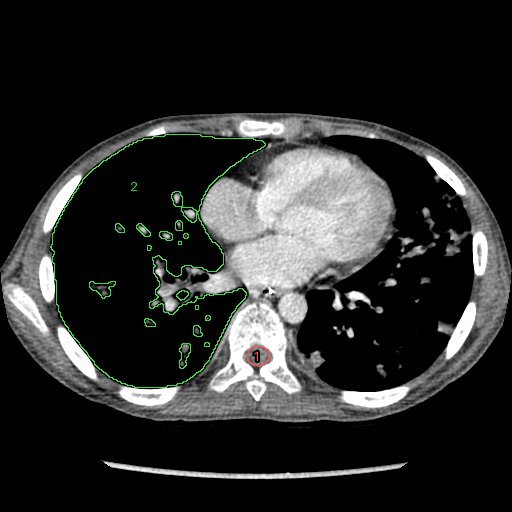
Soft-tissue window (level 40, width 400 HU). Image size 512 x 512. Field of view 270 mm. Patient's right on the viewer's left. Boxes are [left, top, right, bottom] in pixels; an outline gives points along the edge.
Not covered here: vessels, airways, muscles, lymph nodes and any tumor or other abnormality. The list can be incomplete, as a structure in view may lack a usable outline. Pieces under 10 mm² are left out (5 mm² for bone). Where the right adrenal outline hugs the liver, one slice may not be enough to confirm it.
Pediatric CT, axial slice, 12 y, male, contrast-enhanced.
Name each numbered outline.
1: spinal canal
2: right lung
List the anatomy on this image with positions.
- Spinal canal: [247, 346, 269, 366]
- Right lung: outline 165,134 253,138 262,140 265,145 219,176 201,200 198,217 211,240 221,249 223,264 216,271 185,265 181,274 174,276 166,270 164,259 158,255 152,258 159,286 155,290 158,297 149,303 151,308 162,303 163,310 172,314 182,304 193,302 195,296 202,298 206,294 223,294 238,288 246,292 245,298 231,314 209,360 200,371 176,385 134,387 109,377 99,369 64,324 56,304 54,252 50,246 54,227 64,207 93,168 137,140 with a hole 175,191 182,197 181,206 173,203 171,195 with a hole 182,207 196,211 193,222 183,214 with a hole 91,281 115,283 108,287 110,294 103,298 89,286 with a hole 183,343 190,345 190,351 186,364 181,368 179,349; [176, 290, 188, 300]
- Left lung: outline 336,136 384,140 412,152 431,167 437,184 444,182 452,190 441,195 444,206 453,208 457,213 459,209 452,205 452,201 458,199 469,223 466,229 449,227 442,232 446,235 443,257 459,254 462,245 469,240 473,267 469,297 458,319 437,321 435,330 443,334 447,342 420,373 398,385 374,391 337,387 318,374 317,370 326,360 323,351 304,352 298,344 298,333 308,313 306,296 312,290 328,290 333,295 331,307 335,312 345,308 355,310 360,306 359,302 381,314 384,308 373,305 363,291 341,291 337,284 367,266 394,238 399,247 399,254 394,254 396,269 404,260 424,256 443,238 435,231 437,221 426,205 413,213 421,216 430,239 418,243 411,235 400,234 402,230 398,225 397,212 401,206 396,204 390,184 364,160 363,155 328,142 with a hole 391,271 398,283 392,288 378,286 377,282 with a hole 422,275 435,277 431,284 419,286 with a hole 342,324 354,328 351,340 343,332 337,336 331,328 with a hole 378,361 385,364 388,372 384,381 374,367
- Heart: outline 286,142 318,143 348,152 369,165 389,192 391,216 382,248 365,265 333,283 290,287 257,279 231,260 204,222 204,198 220,178 258,152
- Esophagus: [257, 285, 278, 298]
- Skeleton: outline 16,288 21,289 34,303 46,327 45,331 42,331 11,300 10,297 14,296 13,290; [39, 257, 54, 301]; outline 77,175 80,176 78,183 61,209 53,225 47,231 45,231 43,227 44,221 51,203 59,191 72,178; outline 59,328 63,328 70,335 89,359 94,369 94,378 86,375 69,358 62,347 58,336; [120, 388, 176, 405]; [150, 128, 164, 134]; outline 253,302 266,304 277,315 282,325 285,338 285,364 298,385 297,390 291,393 278,384 267,381 260,374 260,369 273,359 273,355 267,347 257,341 252,342 242,354 242,359 253,371 251,375 231,383 222,391 216,391 210,387 215,374 230,360 229,336 232,324 239,312; [240, 121, 283, 136]; [247, 380, 265, 400]; [343, 387, 407, 407]; outline 428,156 440,161 452,171 463,185 465,193 458,193 444,179 440,177 429,162 427,158; outline 470,303 473,303 475,306 475,316 472,326 456,352 450,357 447,357 446,356 448,343 464,311; [473, 232, 487, 274]
- Outer skin contour: outline 239,112 306,113 369,122 428,144 461,167 493,212 510,249 511,261 510,301 500,327 486,351 467,372 409,409 368,421 286,423 242,419 182,422 134,417 90,401 61,384 30,356 14,333 1,301 0,266 50,186 90,149 148,122 175,116